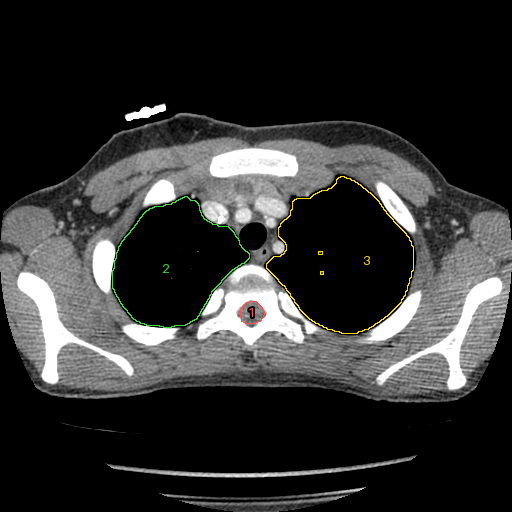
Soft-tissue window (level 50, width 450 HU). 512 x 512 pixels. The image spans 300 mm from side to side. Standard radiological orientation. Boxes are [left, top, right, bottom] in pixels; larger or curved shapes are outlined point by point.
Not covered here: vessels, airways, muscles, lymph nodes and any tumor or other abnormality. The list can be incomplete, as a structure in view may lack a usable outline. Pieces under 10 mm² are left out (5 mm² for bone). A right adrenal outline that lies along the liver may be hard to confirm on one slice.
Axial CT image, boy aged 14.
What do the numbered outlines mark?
1: spinal canal
2: right lung
3: left lung
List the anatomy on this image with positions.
| Organ or tissue | Where |
|---|---|
| Spinal canal | [239, 301, 264, 323] |
| Right lung | outline 184,196 198,203 205,219 219,226 228,226 249,253 249,258 211,292 196,319 171,327 146,325 131,317 112,288 116,252 146,210 170,204 |
| Left lung | outline 340,176 354,180 370,192 406,233 413,246 413,270 401,302 379,322 357,333 327,329 309,319 266,268 266,263 273,256 279,256 286,249 278,236 278,227 290,214 292,201 309,198 330,188 |
| Esophagus | [254, 247, 269, 260] |
| Bones | outline 22,272 31,273 39,277 49,286 54,295 58,319 70,333 84,342 124,358 132,368 131,374 129,375 114,361 99,352 75,342 67,342 59,349 56,355 57,380 54,383 44,380 42,370 45,363 45,340 41,330 42,321 35,302 17,285 17,279; [92, 241, 114, 291]; [124, 324, 175, 345]; [144, 180, 175, 204]; outline 219,289 223,290 224,296 232,291 244,294 249,291 273,290 276,294 280,292 286,294 301,316 294,316 286,312 281,306 279,298 277,300 278,308 284,317 299,325 303,339 300,343 290,339 282,332 269,330 249,344 240,335 228,329 213,331 204,338 198,338 200,325 218,316 225,306 225,300 222,297 215,311 203,313 213,293 with a hole 251,299 256,301 266,313 252,328 248,327 236,314 239,307; [209, 148, 297, 177]; outline 251,264 259,266 265,270 269,275 269,278 264,279 255,273 248,273 243,275 237,281 233,280 232,275 237,269; [305, 322, 315, 333]; outline 416,292 419,292 420,294 418,306 411,319 405,326 390,337 381,340 371,340 370,338 373,334 373,331 390,317 410,295; outline 379,183 386,185 405,206 411,215 415,225 413,231 403,226 386,208 378,193 377,185; outline 492,277 498,278 502,283 501,291 478,305 472,314 472,319 460,345 459,366 465,377 463,385 449,388 447,382 450,366 444,355 439,352 429,352 413,359 379,383 377,378 388,368 445,338 458,323 465,298 469,291 476,284 |
| Skin surface | outline 188,113 249,126 327,120 379,126 411,143 456,186 501,206 510,215 510,300 491,355 473,388 460,398 433,403 380,401 312,387 184,387 103,399 59,397 40,389 20,355 1,300 1,216 22,197 74,173 125,126 145,127 176,120 |